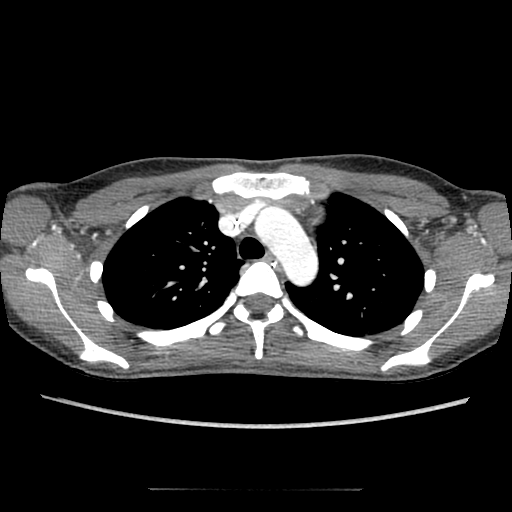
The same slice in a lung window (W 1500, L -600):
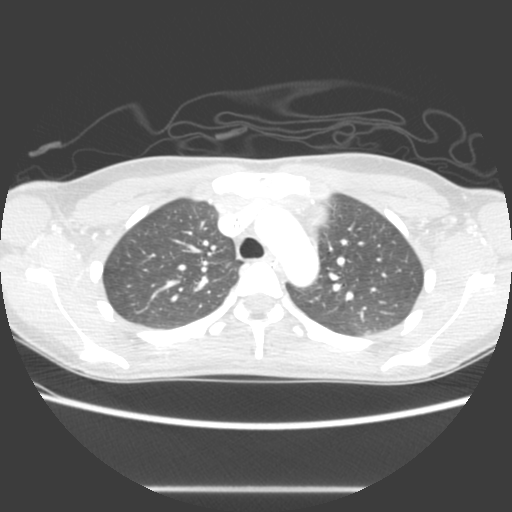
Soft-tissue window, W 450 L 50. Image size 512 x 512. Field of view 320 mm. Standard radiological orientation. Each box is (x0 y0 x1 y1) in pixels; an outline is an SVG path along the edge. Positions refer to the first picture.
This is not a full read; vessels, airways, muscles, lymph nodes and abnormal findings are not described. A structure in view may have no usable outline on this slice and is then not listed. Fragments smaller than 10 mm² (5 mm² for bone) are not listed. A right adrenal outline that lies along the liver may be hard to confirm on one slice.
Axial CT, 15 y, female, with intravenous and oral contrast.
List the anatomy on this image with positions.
The spinal canal is at outline M255 293H263L267 295L272 302L270 309L261 315H255L251 313L246 307V299L250 295Z. Right lung at outline M183 194L205 199L216 207L219 228L232 238L233 252L242 266L239 279L223 303L200 319L172 329L131 325L115 314L102 293L100 280L105 255L123 231L157 205Z. Left lung: outline M336 194L349 196L378 212L399 231L421 264L423 284L410 311L401 321L386 329H369L358 335L334 331L309 317L288 292V284L306 288L318 277L319 230L327 224Z with a hole M334 283L341 284L337 292L331 288Z with a hole M348 291L354 294L351 300L345 299Z. The esophagus is at (263 254 282 273). Bones at outline M29 268H44L51 273L55 282L59 303L65 313L73 320L80 332L98 346L123 358L127 363L126 367H123L111 361H89L81 357V354L85 348L80 334L61 311L52 291L45 284L38 281H32L26 276V271Z; (90 262 101 281); (98 301 112 321); (126 206 147 226); outline M256 262L265 263L275 274L281 290L279 297L262 292L238 295L218 319L223 326L217 333H211L207 329L199 337L177 341L169 345H155L140 336L142 332L179 328L212 314L224 304L238 286L244 272Z; outline M236 172L252 174H274L283 172L301 176L308 182V191L306 193H290L281 198L274 199L265 195L243 197L233 191L218 193L214 190L212 184L217 178Z; outline M284 298L298 312L328 330L344 336L361 338L367 340L369 343L359 350H344L322 341L311 339L304 324L284 307L281 318L265 326L263 330L261 356L257 357L256 343L251 326L247 322L237 318L234 314V309L240 304L248 312V319L250 321L258 320L264 322L268 318L270 310L277 304H281Z; outline M473 274H490L493 276V282L487 287L473 290L469 294L461 310L432 341L427 352L428 361L421 364L402 363L384 369L383 365L390 358L399 354L409 352L419 347L436 334L437 331L448 322L456 313L461 302L466 283Z; (385 210 407 233); outline M417 310L421 312V317L419 321L410 331L407 333H403L402 332L406 319L410 314Z; (424 270 435 291). Skin surface: outline M331 154H368L406 162L458 186L495 192L503 199L510 213V298L497 337L489 347L454 369L406 383L330 381L254 373H209L144 381H112L61 365L31 347L12 327L1 298L0 229L6 201L20 186L75 180L124 162L162 156L269 160Z.